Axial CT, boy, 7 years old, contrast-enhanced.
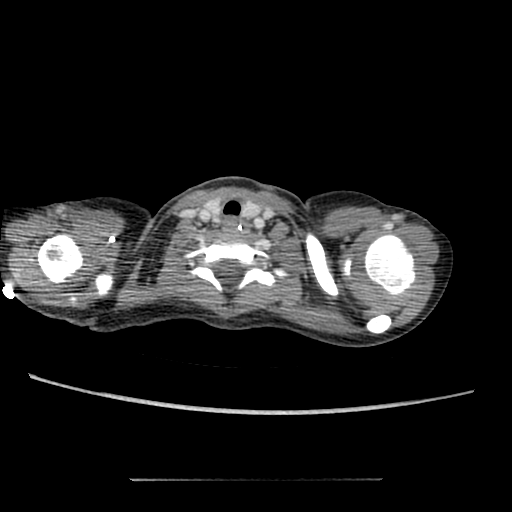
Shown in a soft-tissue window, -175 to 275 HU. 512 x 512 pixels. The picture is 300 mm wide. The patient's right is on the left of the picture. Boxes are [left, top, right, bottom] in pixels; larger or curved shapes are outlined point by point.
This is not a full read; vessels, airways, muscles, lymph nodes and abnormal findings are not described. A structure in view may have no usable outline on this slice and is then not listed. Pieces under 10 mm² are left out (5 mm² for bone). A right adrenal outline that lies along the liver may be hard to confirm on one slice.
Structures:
[{"structure": "spinal canal", "location": ["[213, 258, 243, 286]"]},
{"structure": "esophagus", "location": ["[220, 218, 250, 234]"]},
{"structure": "skeleton", "location": ["[37, 235, 82, 282]", "[96, 274, 111, 294]", "outline 222,243 246,244 251,248 263,252 267,257 255,253 253,255 252,263 243,263 237,258 228,257 221,257 217,260 206,263 204,260 206,255 203,252 191,257 186,256 191,252 198,250 203,245 205,247 208,247 212,244", "outline 197,267 208,268 218,281 221,289 219,290 211,282 205,280 197,274 193,274 192,270", "outline 253,268 257,268 262,271 270,273 273,276 274,280 272,284 269,286 260,283 254,279 240,287 239,285 244,279 246,273", "outline 309,235 313,236 319,242 324,251 328,271 337,288 337,293 335,295 332,295 325,291 319,284 315,276 309,259 306,243 306,239", "[344, 260, 350, 274]", "[365, 235, 414, 294]", "[367, 314, 391, 332]"]},
{"structure": "outer skin contour", "location": ["outline 226,176 250,178 299,196 354,191 418,214 436,227 451,247 451,272 441,297 430,313 403,335 378,345 344,347 284,329 223,329 187,319 100,332 42,315 1,290 1,217 8,210 93,197 121,198 147,209 156,209 188,188"]}]